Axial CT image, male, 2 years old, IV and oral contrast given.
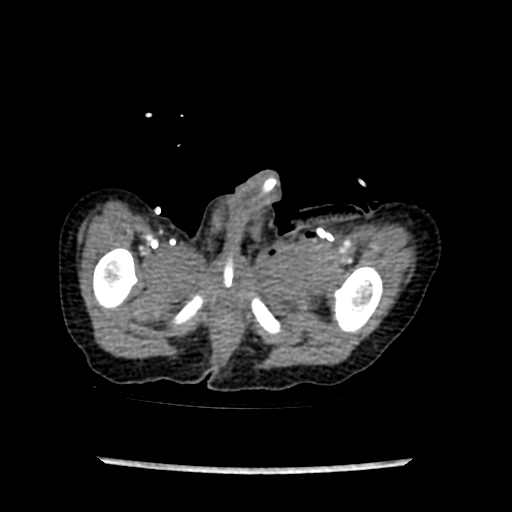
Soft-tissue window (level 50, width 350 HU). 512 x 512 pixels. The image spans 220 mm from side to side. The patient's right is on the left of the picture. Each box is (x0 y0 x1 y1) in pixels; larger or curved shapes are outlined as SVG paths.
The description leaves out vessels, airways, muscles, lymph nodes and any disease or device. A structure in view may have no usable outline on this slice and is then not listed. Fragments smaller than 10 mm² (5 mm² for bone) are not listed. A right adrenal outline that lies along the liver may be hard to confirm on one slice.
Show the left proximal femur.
At (334 267 382 331).
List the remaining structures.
Gonad (testis): (210 204 226 233)
Right proximal femur: (92 248 137 307)
Other bones: (176 296 201 323); (252 298 279 332)
Outer skin contour: outline M258 174H269L277 181L279 188L273 201V211L275 223L282 234L290 231L295 221L347 214L354 208L365 211L387 202L414 204L431 216L441 242L439 261L423 300L407 326L370 365L335 387L300 383L276 391H214L205 380L194 384L166 379L122 384L97 375L70 335L60 305L58 244L70 209L91 192L119 188L151 204L191 236L198 229L205 210L217 198Z